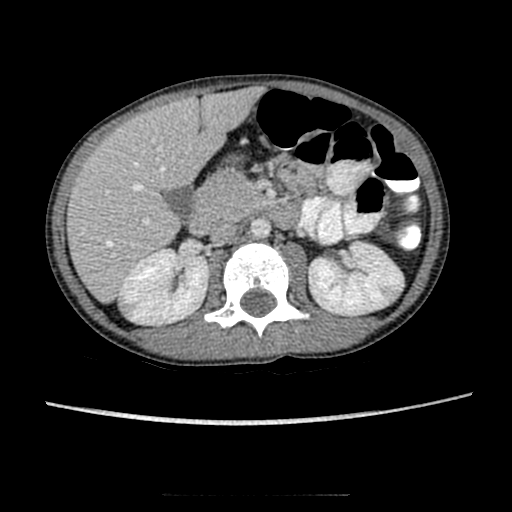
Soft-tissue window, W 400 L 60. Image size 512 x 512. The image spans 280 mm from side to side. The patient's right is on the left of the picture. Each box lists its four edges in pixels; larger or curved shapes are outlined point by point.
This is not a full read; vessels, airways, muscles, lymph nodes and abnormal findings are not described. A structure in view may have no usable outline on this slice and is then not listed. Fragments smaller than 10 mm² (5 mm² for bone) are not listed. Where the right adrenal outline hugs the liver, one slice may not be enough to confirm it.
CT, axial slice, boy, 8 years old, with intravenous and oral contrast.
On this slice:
Liver at outline (253, 86) (264, 86) (266, 90) (240, 123) (226, 132) (221, 146) (195, 178) (185, 185) (161, 192) (180, 224) (172, 239) (126, 272) (109, 303) (99, 302) (75, 267) (67, 236) (69, 197) (85, 161) (103, 140) (140, 114) (192, 97). Right kidney: outline (165, 248) (175, 253) (203, 255) (207, 268) (207, 287) (203, 301) (196, 310) (170, 324) (133, 323) (120, 311) (118, 294) (128, 274) (138, 263). Gallbladder: outline (185, 186) (192, 187) (193, 197) (192, 210) (189, 220) (186, 223) (183, 223) (170, 208) (164, 197) (164, 193) (169, 190). Duodenum at outline (204, 215) (213, 216) (217, 220) (217, 226) (210, 233) (202, 237) (196, 237) (190, 233) (188, 227) (189, 224) (193, 219); outline (280, 205) (293, 206) (297, 210) (297, 219) (293, 226) (289, 229) (281, 228) (273, 220) (270, 214) (270, 211) (275, 206). Pancreas: outline (224, 172) (234, 172) (245, 176) (264, 198) (263, 205) (256, 212) (241, 222) (228, 225) (220, 224) (218, 217) (211, 212) (195, 213) (193, 207) (197, 189) (212, 177). Stomach: left=218, top=150, right=248, bottom=167. The vertebral canal is at outline (255, 288) (263, 288) (267, 290) (277, 302) (276, 306) (272, 310) (260, 317) (254, 316) (247, 312) (241, 306) (240, 302) (242, 296) (248, 290). Large bowel: outline (268, 87) (349, 104) (375, 118) (393, 133) (412, 155) (424, 194) (421, 240) (415, 250) (401, 249) (389, 239) (390, 194) (386, 182) (373, 172) (379, 161) (378, 152) (366, 125) (354, 117) (330, 128) (305, 133) (287, 149) (278, 147) (260, 128) (256, 116) (258, 103). Small bowel: outline (351, 121) (361, 123) (372, 140) (375, 163) (371, 172) (384, 185) (387, 200) (372, 233) (322, 246) (297, 235) (300, 204) (277, 182) (271, 162) (277, 154) (292, 149) (308, 136). The left kidney is at outline (356, 241) (374, 244) (393, 261) (403, 274) (403, 290) (393, 302) (376, 311) (336, 315) (321, 307) (312, 297) (308, 270) (310, 264) (319, 258) (335, 263) (345, 260) (350, 255) (350, 245). Bone: outline (251, 243) (264, 244) (278, 253) (288, 269) (286, 301) (302, 314) (307, 314) (307, 317) (284, 321) (273, 320) (265, 325) (260, 335) (253, 324) (243, 319) (230, 326) (222, 326) (216, 321) (207, 321) (204, 318) (205, 314) (224, 306) (227, 296) (224, 286) (226, 264) (235, 251) with a hole (255, 275) (261, 280) (260, 285) (277, 299) (277, 305) (259, 318) (246, 313) (239, 304) (243, 293) (254, 285) (252, 277). Body surface (skin) at outline (228, 74) (283, 74) (334, 84) (387, 108) (411, 125) (427, 144) (447, 197) (447, 254) (439, 277) (423, 304) (407, 321) (379, 341) (354, 353) (324, 359) (289, 358) (226, 367) (171, 365) (141, 357) (108, 341) (78, 315) (62, 293) (46, 249) (46, 211) (56, 175) (73, 146) (99, 121) (146, 94) (186, 80).